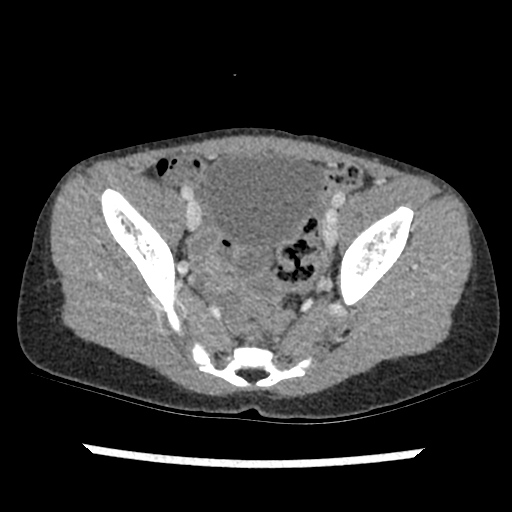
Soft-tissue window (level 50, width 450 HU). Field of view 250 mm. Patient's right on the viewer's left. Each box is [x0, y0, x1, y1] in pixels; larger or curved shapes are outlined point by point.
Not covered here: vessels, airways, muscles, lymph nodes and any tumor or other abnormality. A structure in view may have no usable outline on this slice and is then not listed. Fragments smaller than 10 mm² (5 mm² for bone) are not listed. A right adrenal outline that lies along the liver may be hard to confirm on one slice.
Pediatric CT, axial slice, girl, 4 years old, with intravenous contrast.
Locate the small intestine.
Outline 178,153 197,154 207,162 200,180 200,191 212,228 237,246 256,251 273,249 274,263 269,278 271,285 284,295 269,311 225,322 221,310 216,305 208,305 188,283 190,267 186,237 202,223 202,209 189,185 169,185 153,173 156,160.
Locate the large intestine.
Outline 280,303 291,306 295,311 296,318 272,345 268,347 251,345 237,339 228,330 229,324 268,314; outline 345,161 355,162 362,168 364,182 355,190 335,191 325,205 321,216 320,234 328,255 323,271 311,291 303,294 284,292 272,281 272,271 277,265 275,252 298,232 316,208 324,188 321,167 327,163.
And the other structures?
Urinary bladder: outline 240,152 295,156 311,163 321,177 321,191 308,216 292,235 273,247 253,249 237,244 221,234 208,216 203,195 204,174 218,157
Bones: outline 107,189 121,194 168,246 174,263 176,287 173,310 179,321 179,330 173,328 163,305 109,230 101,203 101,196; outline 196,344 202,347 208,355 210,363 216,370 223,370 234,358 234,351 238,348 245,347 258,348 270,352 272,355 271,363 280,371 289,370 303,360 308,359 310,361 309,364 302,369 304,371 303,375 284,378 270,386 259,386 256,384 270,374 263,366 241,366 235,369 234,373 245,380 248,385 237,386 219,376 202,371 199,368 201,365 195,361 192,352; outline 400,206 408,207 413,212 403,249 391,267 361,298 352,304 347,304 340,287 341,263 346,250 362,232
Skin surface: outline 238,127 268,128 336,140 406,162 450,185 469,206 481,228 495,277 499,324 495,343 484,364 469,377 418,397 373,411 330,419 279,419 253,413 172,409 69,381 37,367 23,351 18,337 18,298 38,218 62,177 83,160 112,150